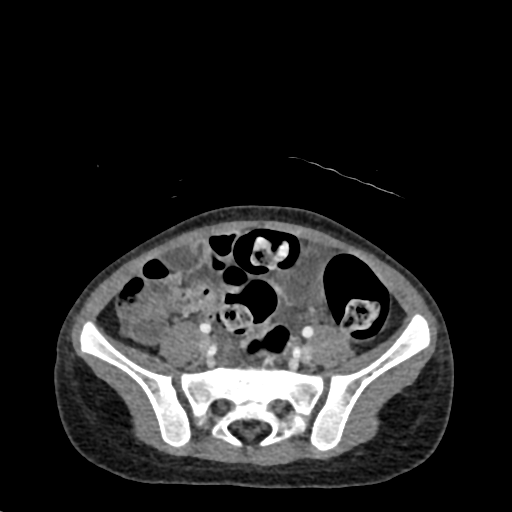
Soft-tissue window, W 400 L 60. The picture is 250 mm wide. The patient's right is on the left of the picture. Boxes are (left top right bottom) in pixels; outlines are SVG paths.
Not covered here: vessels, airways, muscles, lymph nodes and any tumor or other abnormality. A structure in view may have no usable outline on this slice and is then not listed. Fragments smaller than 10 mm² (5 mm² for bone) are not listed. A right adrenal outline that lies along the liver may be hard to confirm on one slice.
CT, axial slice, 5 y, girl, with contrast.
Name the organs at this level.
Small intestine and large intestine.
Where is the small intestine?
Outline M222 232H237L238 234L233 240L229 259L219 270L214 284L202 281L191 284L184 283L167 261L160 256L161 252L176 245Z; (278 241 331 306).
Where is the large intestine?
Outline M256 226L291 232L301 244L299 258L292 268L275 270L266 276L279 296L273 318L291 331V340L283 353L247 355L239 337L226 333L215 315L210 319L200 311L172 313L163 337L155 345L121 334L116 297L122 285L142 263L151 257L161 259L179 286L205 284L214 290L217 301L219 276L230 261L236 239Z; outline M342 251L355 253L363 258L390 292L391 307L387 322L377 335L366 341L353 340L336 326L324 297V266L334 254Z.
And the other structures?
Bones: outline M87 322H90L114 349L137 366L171 378L175 396L188 422L189 438L184 444L174 446L164 440L156 413L147 394L127 372L104 359L82 351L80 336Z; outline M216 368L283 370L318 376L323 386L303 429L262 445L261 442L271 434L272 425L257 417H240L226 426L240 443L235 445L215 435L198 421L182 388L184 374Z with a hole M216 397L231 399L236 408L225 417H218L207 409Z with a hole M277 397L288 399L295 408L281 420L266 410L267 403Z; outline M416 315L421 316L427 323L428 344L368 383L353 404L337 443L325 450L318 449L312 443L311 436L318 414L326 403L332 377L353 374L372 364L395 343Z
Skin surface: outline M241 205L293 207L325 216L396 260L431 295L445 322L451 345L453 395L443 435L433 452L419 465L381 483L339 489L169 485L144 483L116 475L89 461L73 446L58 413L54 365L60 329L79 295L103 269L160 232L203 212Z